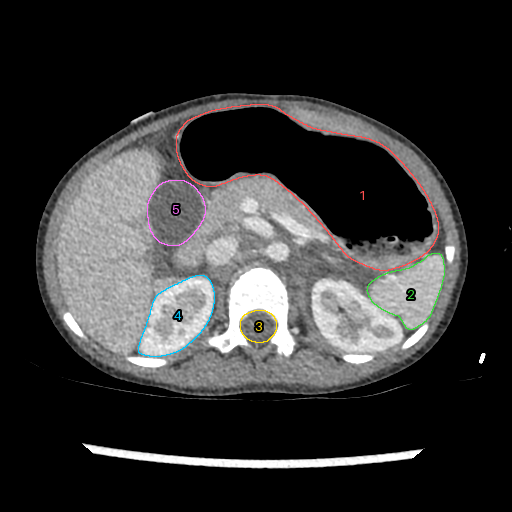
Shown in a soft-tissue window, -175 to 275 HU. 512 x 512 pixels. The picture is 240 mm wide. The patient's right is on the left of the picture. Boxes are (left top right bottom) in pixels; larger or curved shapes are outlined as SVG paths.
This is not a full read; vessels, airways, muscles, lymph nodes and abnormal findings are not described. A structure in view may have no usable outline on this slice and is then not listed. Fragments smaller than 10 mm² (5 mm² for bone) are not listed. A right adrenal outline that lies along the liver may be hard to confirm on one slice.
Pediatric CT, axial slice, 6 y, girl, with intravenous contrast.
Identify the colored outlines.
1: stomach
2: spleen
3: spinal canal
4: right kidney
5: gallbladder
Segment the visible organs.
- Liver: outline M133 148H144L159 158L161 169L145 199L144 219L152 243L155 274L159 278L178 279L153 295L133 350L127 355H120L95 341L73 317L60 287L55 251L64 212L83 183L102 165Z; outline M293 107L307 108L329 114L353 124L361 129L364 132V134L358 135L310 125L297 118L289 111V109Z
- Right kidney: outline M195 275L206 276L214 291L212 312L204 328L191 342L176 352L161 356L139 353L138 345L155 296L166 288Z
- Gallbladder: outline M168 180H184L193 185L202 196L205 205V214L200 225L186 241L179 245H167L159 242L153 236L148 224V200L155 188Z
- Duodenum: outline M206 216H208L211 224L217 231V233L205 246L204 263L196 269L192 270H183L177 268L173 264V256L175 252L199 230Z
- Stomach: outline M250 104L272 105L313 128L369 138L388 148L420 184L435 211L438 234L430 249L405 265L388 270L374 269L348 257L300 201L265 175L243 176L216 186H205L192 180L177 156L176 135L179 129L187 120L205 112Z
- Pancreas: outline M255 176L267 177L286 190L309 212L320 229H315L280 213L263 211L258 202L250 196H245L240 201L239 207L243 214L236 223L226 228H217L210 217V207L217 193L228 185Z
- Spinal canal: (240 310 276 342)
- Left kidney: outline M325 277L339 278L350 283L381 312L395 319L403 332L402 340L387 349L372 353H349L330 344L320 333L311 307L312 286L318 279Z
- Left adrenal gland: (319 252 346 266)
- Spleen: outline M431 253H439L443 258L444 276L441 288L426 321L413 329H408L397 315L381 309L371 301L366 290L367 286L378 276L408 268Z
- Bones: (64 313 81 334); (131 357 163 367); outline M253 268L270 270L285 288L287 329L293 340L292 350L286 355L281 353L272 341L278 326L276 320L262 309L250 310L239 322L245 344L222 351L209 342L210 339L221 335L228 328L230 290L244 273Z; (345 354 370 363); (404 326 426 347); (446 247 453 259)
- Skin surface: outline M228 94L307 96L338 104L394 130L414 144L437 169L451 192L462 221L467 263L461 293L449 323L437 341L416 361L374 383L326 395L244 393L202 399L110 376L81 357L58 331L40 292L36 243L43 212L60 180L82 156L138 117L177 104Z